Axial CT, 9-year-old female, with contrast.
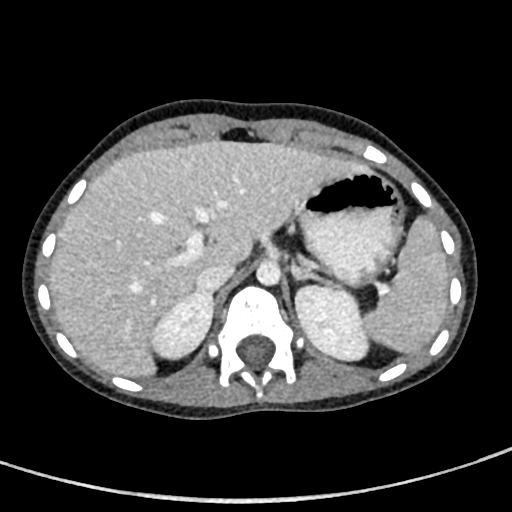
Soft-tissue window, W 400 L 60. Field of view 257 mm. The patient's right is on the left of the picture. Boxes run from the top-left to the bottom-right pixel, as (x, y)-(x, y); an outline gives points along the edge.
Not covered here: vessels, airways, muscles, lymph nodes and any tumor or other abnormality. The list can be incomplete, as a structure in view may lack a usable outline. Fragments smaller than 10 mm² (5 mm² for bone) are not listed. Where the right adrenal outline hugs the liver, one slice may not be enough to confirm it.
Anatomy:
| Label | Position |
|---|---|
| Spinal canal | (236, 335)-(275, 369) |
| Liver | outline (210, 141) (277, 144) (365, 165) (318, 184) (293, 207) (283, 222) (253, 241) (242, 262) (235, 265) (223, 261) (201, 270) (193, 290) (169, 306) (151, 326) (149, 345) (155, 370) (150, 377) (134, 378) (108, 373) (89, 362) (70, 344) (54, 312) (49, 291) (49, 269) (62, 225) (97, 176) (124, 156); 94.2 cm² |
| Spleen | outline (422, 215) (435, 226) (441, 239) (448, 295) (435, 335) (419, 349) (404, 352) (369, 337) (364, 316) (390, 293) (400, 252) (412, 224); 17.6 cm² |
| Stomach | outline (358, 168) (375, 170) (395, 186) (404, 206) (404, 224) (399, 244) (383, 271) (368, 284) (354, 287) (334, 277) (313, 257) (305, 245) (294, 208) (321, 183); 23.9 cm² |
| Left adrenal gland | outline (292, 260) (294, 260) (300, 266) (304, 268) (309, 268) (318, 275) (337, 283) (339, 287) (333, 288) (313, 280) (297, 279) (293, 276) (291, 272) (290, 265); 1.3 cm² |
| Right kidney | outline (198, 291) (206, 292) (213, 298) (212, 318) (205, 335) (196, 348) (183, 357) (166, 358) (161, 356) (151, 345) (151, 333) (155, 323) (179, 301); 7.4 cm² |
| Left kidney | outline (309, 285) (344, 291) (355, 300) (369, 344) (364, 356) (349, 361) (337, 359) (322, 352) (311, 342) (300, 323) (295, 305) (296, 293) (302, 287); 10.3 cm² |
| Bones | (38, 285)-(50, 309); (42, 234)-(55, 256); (56, 333)-(76, 356); (67, 180)-(86, 203); (113, 377)-(141, 391); (210, 346)-(217, 355); outline (248, 288) (262, 290) (272, 295) (282, 320) (292, 331) (289, 349) (295, 379) (291, 383) (287, 381) (286, 373) (282, 369) (269, 366) (276, 346) (268, 336) (261, 333) (251, 333) (236, 344) (235, 352) (243, 366) (229, 375) (226, 386) (220, 383) (222, 349) (218, 335) (224, 327) (233, 298); (241, 372)-(255, 385); (263, 374)-(269, 382); (297, 339)-(303, 347); (363, 145)-(386, 163); (379, 364)-(405, 381); (411, 182)-(431, 206); (430, 330)-(448, 355); (441, 231)-(454, 253); (450, 278)-(460, 303) |
| Skin surface | outline (190, 99) (288, 102) (332, 109) (379, 130) (434, 179) (465, 220) (473, 241) (477, 267) (476, 296) (469, 324) (458, 349) (443, 368) (403, 391) (344, 409) (258, 411) (201, 420) (161, 415) (104, 397) (78, 382) (56, 362) (30, 321) (22, 291) (25, 251) (40, 212) (67, 174) (115, 127) (155, 106) |